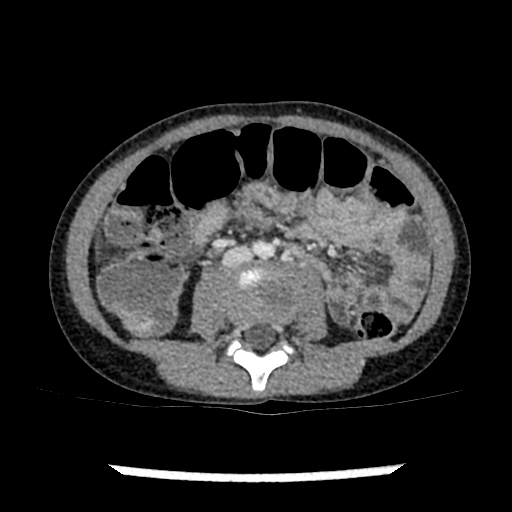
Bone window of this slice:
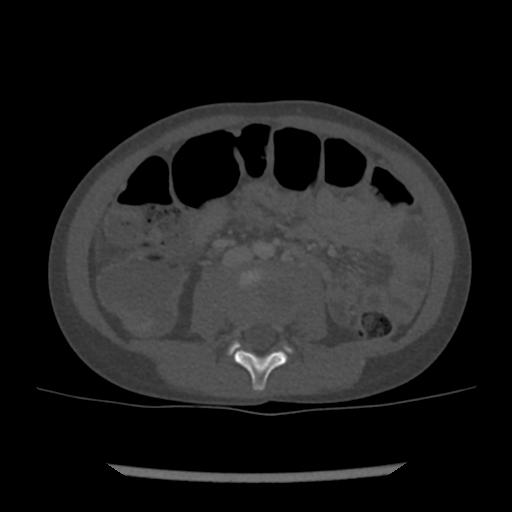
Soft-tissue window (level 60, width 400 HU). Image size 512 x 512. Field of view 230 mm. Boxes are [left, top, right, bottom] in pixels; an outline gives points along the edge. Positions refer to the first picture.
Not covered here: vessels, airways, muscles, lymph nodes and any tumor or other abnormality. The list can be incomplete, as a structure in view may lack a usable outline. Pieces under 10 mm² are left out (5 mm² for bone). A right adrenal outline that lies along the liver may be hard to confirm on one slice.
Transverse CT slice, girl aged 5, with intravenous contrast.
Anatomy:
Large intestine at outline 152,153 161,154 168,162 170,190 175,203 187,214 194,250 178,295 178,314 173,327 161,336 144,338 124,331 103,308 96,277 120,253 117,245 104,238 102,223 105,213 131,170; [354, 309, 399, 340]. Small intestine: outline 244,122 284,124 341,136 367,152 378,164 389,166 411,189 427,225 432,269 423,300 406,325 401,325 385,311 371,307 361,307 349,327 333,320 323,277 311,264 298,259 283,242 302,244 307,251 322,256 336,277 349,273 366,287 386,286 395,263 384,253 366,253 332,240 288,239 285,232 304,220 297,211 290,211 274,225 267,226 233,217 205,245 195,244 190,217 172,190 169,157 192,136. Spinal canal at [244, 323, 275, 350]. Bones at outline 234,341 237,341 240,344 238,348 239,349 249,351 258,357 264,357 273,351 282,351 285,345 291,348 292,351 290,353 286,351 286,362 275,367 268,374 264,388 262,390 255,390 252,387 252,378 250,373 242,365 234,361 232,354 228,354 228,349; [241, 271, 259, 283]. The skin surface is at outline 279,101 319,102 358,114 412,146 440,176 463,219 470,256 467,296 450,338 426,368 404,383 375,395 340,402 210,407 149,397 106,379 71,346 60,327 50,295 52,239 71,195 108,153 166,117 214,104.